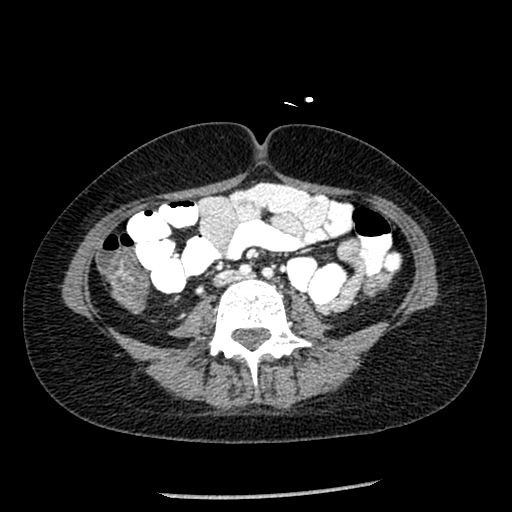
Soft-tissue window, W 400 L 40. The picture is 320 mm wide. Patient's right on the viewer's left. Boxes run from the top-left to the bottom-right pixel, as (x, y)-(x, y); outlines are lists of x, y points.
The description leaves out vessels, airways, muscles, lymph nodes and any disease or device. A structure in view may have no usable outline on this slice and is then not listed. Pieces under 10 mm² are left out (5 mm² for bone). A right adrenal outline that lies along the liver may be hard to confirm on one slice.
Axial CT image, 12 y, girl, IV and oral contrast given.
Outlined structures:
Large intestine: outline (109, 232) (125, 232) (132, 238) (135, 256) (148, 276) (147, 301) (140, 312) (133, 312) (115, 300) (105, 278) (96, 265) (96, 250); outline (382, 272) (388, 273) (391, 277) (391, 280) (383, 291) (375, 297) (371, 298) (363, 292) (362, 285) (368, 277); 13.5 cm²
Small intestine: outline (259, 182) (280, 183) (307, 193) (322, 193) (329, 198) (374, 208) (389, 220) (392, 244) (402, 255) (403, 265) (394, 272) (382, 270) (366, 276) (350, 306) (333, 314) (317, 311) (311, 299) (292, 286) (286, 261) (306, 255) (312, 256) (319, 266) (336, 261) (348, 275) (352, 275) (354, 271) (337, 257) (336, 250) (338, 242) (355, 235) (352, 232) (288, 252) (247, 247) (237, 261) (216, 259) (203, 272) (191, 276) (179, 293) (169, 294) (157, 289) (136, 254) (135, 240) (126, 230) (128, 218) (136, 212) (167, 202) (227, 196) (238, 190) (247, 190); 79.8 cm²
Bones: outline (244, 280) (258, 280) (273, 286) (281, 296) (286, 321) (290, 323) (289, 330) (310, 344) (295, 347) (289, 354) (278, 358) (270, 353) (262, 354) (256, 364) (256, 384) (247, 360) (240, 354) (227, 358) (222, 350) (214, 355) (211, 353) (210, 343) (216, 331) (215, 320) (221, 297) (233, 284) with a hole (244, 327) (267, 328) (271, 337) (251, 352) (230, 337) (234, 329)
Skin surface: outline (206, 122) (236, 123) (258, 135) (287, 124) (311, 124) (343, 132) (387, 155) (444, 206) (473, 251) (487, 301) (485, 339) (478, 364) (454, 399) (432, 415) (378, 433) (291, 443) (235, 444) (155, 439) (111, 431) (77, 417) (50, 396) (30, 365) (22, 329) (24, 288) (42, 240) (71, 202) (121, 158) (158, 136)